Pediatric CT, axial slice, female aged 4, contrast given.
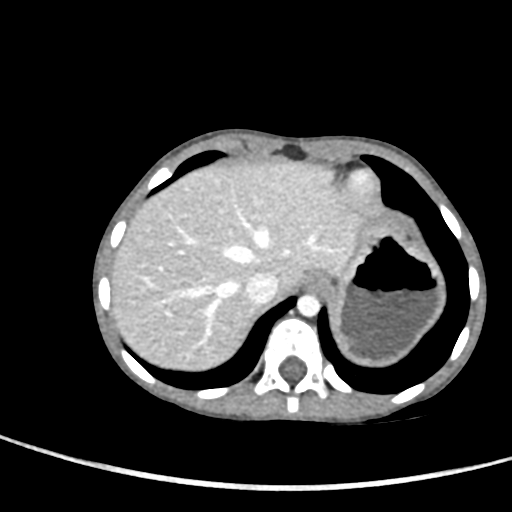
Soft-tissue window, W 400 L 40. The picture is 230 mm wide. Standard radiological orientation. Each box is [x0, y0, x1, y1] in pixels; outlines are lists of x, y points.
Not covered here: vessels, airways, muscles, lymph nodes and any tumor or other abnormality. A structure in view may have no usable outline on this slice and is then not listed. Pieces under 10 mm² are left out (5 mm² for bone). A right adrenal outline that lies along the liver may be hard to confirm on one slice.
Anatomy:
- Liver: outline 248,160 318,164 323,167 319,173 323,183 381,206 383,215 365,227 339,275 320,267 308,268 298,289 263,309 236,350 222,362 198,370 155,365 126,342 114,320 111,280 120,244 140,208 168,185 207,166
- Right lung: outline 290,298 294,300 293,304 271,324 263,348 251,370 228,385 196,387 193,389 191,387 179,387 163,381 152,374 146,367 146,365 149,365 156,370 182,372 184,374 202,374 215,370 229,362 240,351 256,323 265,314; [174, 152, 219, 177]
- Vertebral canal: [278, 356, 306, 383]
- Esophagus: [305, 270, 331, 293]
- Left lung: outline 369,156 398,168 425,193 453,235 467,265 467,314 447,358 424,379 388,393 357,389 338,374 322,348 318,330 321,313 325,313 335,349 346,362 367,370 383,370 407,358 440,321 448,304 448,284 416,218 383,199 382,179 365,160
- Heart: [322, 167, 379, 201]
- Stomach: outline 380,221 399,223 420,240 440,272 444,299 433,323 403,355 383,365 366,365 350,359 341,350 332,329 329,310 340,280 364,234 371,225
- Bone: [98, 278, 110, 309]; [110, 221, 125, 246]; outline 122,351 130,355 153,378 154,381 152,383 147,382 134,373 125,362 122,355; [148, 167, 171, 188]; [198, 388, 227, 399]; outline 288,319 297,319 314,331 321,356 321,371 329,364 331,365 337,376 350,388 350,391 343,392 335,388 323,376 325,397 321,397 316,390 311,388 296,392 296,386 307,373 307,366 294,354 287,355 277,367 279,375 288,385 287,391 279,388 269,389 260,394 255,391 264,375 266,367 264,355 270,337 274,329; [287, 397, 298, 412]; [392, 384, 423, 403]; [441, 206, 460, 237]; [451, 328, 468, 359]; [469, 267, 479, 299]
- Body surface (skin): outline 228,129 288,136 347,135 365,138 401,151 429,176 471,240 481,270 484,293 481,324 475,343 460,368 441,388 389,415 360,424 233,422 204,417 158,396 130,377 117,363 100,332 92,293 94,262 106,227 127,195 163,157 196,138